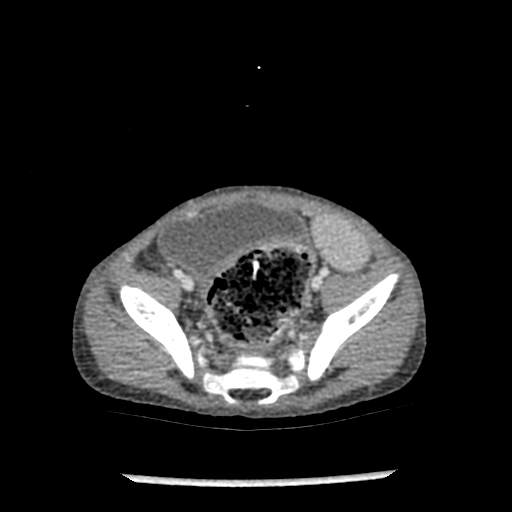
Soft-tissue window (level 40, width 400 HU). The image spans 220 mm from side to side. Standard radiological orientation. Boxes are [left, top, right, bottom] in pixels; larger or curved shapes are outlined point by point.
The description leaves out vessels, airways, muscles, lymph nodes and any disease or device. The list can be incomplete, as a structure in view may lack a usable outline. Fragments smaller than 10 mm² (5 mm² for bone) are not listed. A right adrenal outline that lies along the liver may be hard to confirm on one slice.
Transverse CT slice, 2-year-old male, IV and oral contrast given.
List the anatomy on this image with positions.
| Organ or tissue | Where |
|---|---|
| Urinary bladder | outline 243,198 264,200 294,212 305,223 308,241 271,240 250,245 232,254 203,278 196,277 160,253 158,234 170,220 194,216; 12.7 cm² |
| Large intestine | outline 274,242 305,246 315,254 316,260 303,311 279,339 264,344 247,324 206,310 202,296 208,280 234,256 250,247; 14.5 cm² |
| Rectum | outline 211,314 232,322 246,325 262,344 262,347 240,348 228,345 222,341 216,334 210,319; 1.9 cm² |
| Small intestine | outline 323,213 335,213 347,218 364,234 372,253 366,265 358,271 345,272 332,267 317,250 312,239 310,221 313,216; 5.0 cm² |
| Bones | outline 124,286 138,288 173,314 187,340 191,354 193,364 193,375 191,377 181,370 164,345 139,326 127,312 120,293; [198, 358, 203, 364]; outline 241,368 252,370 257,369 268,372 280,382 294,376 297,381 297,386 287,393 282,393 270,403 260,403 261,400 271,395 272,390 269,387 230,387 226,390 226,393 233,400 232,402 229,402 221,393 211,392 205,387 204,376 206,374 212,376 223,376 233,370; [238, 357, 268, 366]; [290, 351, 303, 370]; outline 391,274 395,274 397,277 381,308 369,321 344,340 322,373 317,378 311,379 308,375 309,359 327,318 352,303 |
| Skin surface | outline 238,184 287,186 332,200 370,222 407,257 423,296 425,349 417,370 402,387 378,399 328,413 258,421 206,417 130,403 105,395 86,382 74,359 72,324 78,297 88,275 111,252 171,208 210,190 |